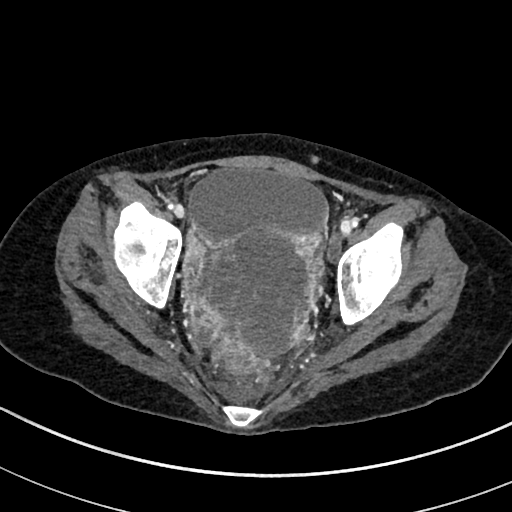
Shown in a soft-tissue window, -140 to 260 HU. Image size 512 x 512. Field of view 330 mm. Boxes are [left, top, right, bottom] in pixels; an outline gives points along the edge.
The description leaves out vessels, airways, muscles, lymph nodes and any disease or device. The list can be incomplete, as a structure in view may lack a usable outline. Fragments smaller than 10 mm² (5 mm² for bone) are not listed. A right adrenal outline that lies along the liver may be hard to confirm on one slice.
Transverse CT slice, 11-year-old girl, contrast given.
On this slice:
The urinary bladder is at outline 234,168 271,170 313,185 323,195 328,207 322,230 310,239 297,239 268,225 256,225 223,243 206,240 190,219 192,189 208,174; 33.7 cm². Rectum: outline 227,351 247,352 253,358 255,363 254,373 247,377 230,377 225,375 220,368 219,360 221,355; 3.5 cm². Uterus and cervix at outline 257,227 268,227 302,242 320,238 323,243 321,279 306,325 289,351 267,362 257,361 244,349 210,351 201,348 192,329 184,289 184,254 191,228 208,243 223,245; 61.5 cm². Bones at outline 134,202 142,204 152,215 165,220 181,234 181,248 162,307 149,303 131,287 114,257 114,233 121,211; outline 226,406 251,408 260,411 260,413 245,425 236,425 231,421 224,411 223,409; outline 391,222 402,229 401,271 398,280 375,309 364,318 347,324 342,319 339,307 339,261 352,246 371,237. The skin surface is at outline 252,133 292,136 387,166 423,182 510,237 511,345 477,385 419,409 388,417 239,437 113,405 67,381 33,369 1,348 1,235 39,193 87,164 134,148 186,138.